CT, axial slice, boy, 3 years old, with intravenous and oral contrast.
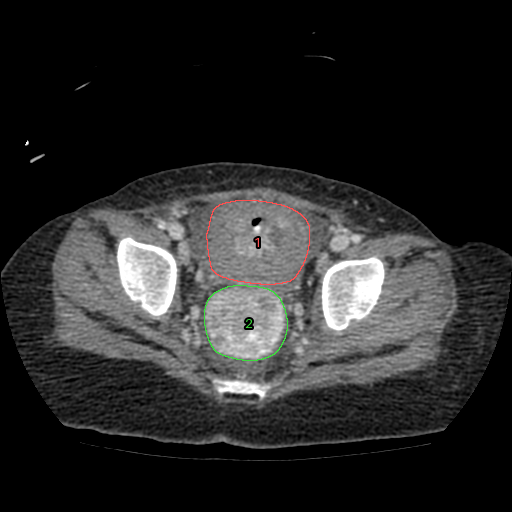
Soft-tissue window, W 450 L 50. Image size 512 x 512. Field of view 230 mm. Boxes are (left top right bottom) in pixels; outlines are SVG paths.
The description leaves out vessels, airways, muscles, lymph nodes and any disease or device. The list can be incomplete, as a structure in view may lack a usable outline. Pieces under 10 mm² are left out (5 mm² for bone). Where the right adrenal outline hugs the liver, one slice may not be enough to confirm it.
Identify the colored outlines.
1: urinary bladder
2: rectum
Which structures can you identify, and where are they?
- Urinary bladder: outline M235 200L281 204L306 219L309 225L308 250L293 279L275 284L250 283L222 277L211 269L206 233L212 211L219 204Z
- Rectum: outline M233 285L267 288L280 298L286 313L287 330L281 346L274 354L257 360H242L222 355L211 346L204 325L206 302L214 292Z
- Bones: outline M128 237L136 242L165 250L175 261L176 282L172 300L167 309L159 315H153L143 308L140 300H133L122 285L117 253L120 242Z; (218 381 265 396); outline M372 257L382 263L384 271L381 291L375 304L360 319L351 318L343 329L337 330L330 327L323 313L321 297L326 272L335 264L343 261L365 260Z
- Skin surface: outline M209 162L281 166L347 182L396 204L446 240L483 242L510 251V302L497 338L477 382L445 425L425 435L401 439L255 450L109 435L74 427L55 413L38 389L18 349L1 302V266L32 233L50 220L149 174Z